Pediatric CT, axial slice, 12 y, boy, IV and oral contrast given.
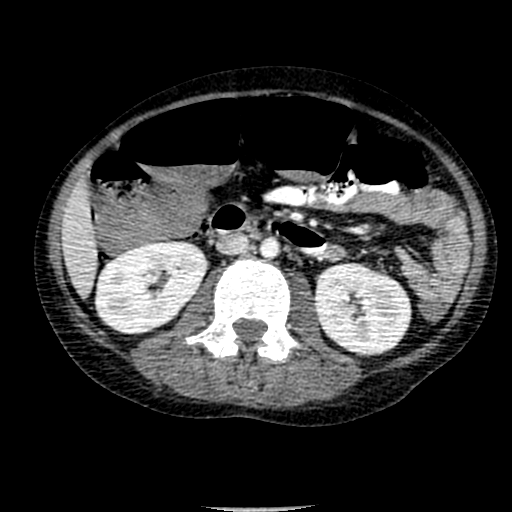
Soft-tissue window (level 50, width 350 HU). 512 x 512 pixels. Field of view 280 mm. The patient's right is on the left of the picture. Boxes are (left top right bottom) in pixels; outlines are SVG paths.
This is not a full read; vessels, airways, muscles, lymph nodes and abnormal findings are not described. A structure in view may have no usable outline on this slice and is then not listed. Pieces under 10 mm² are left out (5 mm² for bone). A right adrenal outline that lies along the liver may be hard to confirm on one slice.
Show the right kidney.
Outline M163 241L189 242L202 251L206 268L201 281L181 308L160 326L137 334L112 328L101 319L96 307V288L102 270L123 252Z.
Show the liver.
Outline M86 170L88 172L89 209L95 234L98 265L91 292L86 299H83L75 290L68 274L61 244V225L70 193Z.
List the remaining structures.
Duodenum: (209 202 247 234); outline M281 219L299 222L321 232L327 238L326 247L321 252L315 254L305 253L293 247L268 226L269 224L277 222Z
Small bowel: outline M372 122L397 126L426 145L448 169L463 195L469 218L471 254L465 278L453 302L417 297L398 264L395 246L399 243L410 246L422 257L427 254L430 244L437 238L428 228L397 226L383 215L363 216L309 206L271 205L261 199L263 192L274 184L305 185L328 178L337 167L348 140L358 129Z
Large bowel: outline M268 93L326 98L346 104L358 112L327 176L309 183L291 181L244 157L210 193L205 222L196 233L182 238L145 241L113 255L104 252L97 229L91 173L95 162L123 133L149 116L184 104Z; (418 300 448 324)
Left kidney: outline M343 263L365 266L388 276L401 284L407 293L411 305L407 327L400 339L381 353L348 349L320 326L315 308L318 280L326 269Z
Bone: outline M250 259L276 268L289 290V310L284 326L296 344L280 360L258 352L259 347L267 345L262 337L268 326L262 319L255 317H239L232 323L236 335L233 342L237 346L232 355L215 356L203 342L188 343L186 339L200 334L213 322L215 291L226 269L239 260Z
Body surface (skin): outline M272 65L319 68L369 82L406 102L443 134L474 175L493 217L497 267L489 306L476 332L454 357L395 404L359 419L328 426L300 427L238 417L187 418L154 411L120 397L92 380L72 360L54 333L42 307L34 273V240L44 200L69 160L103 128L146 98L205 74Z